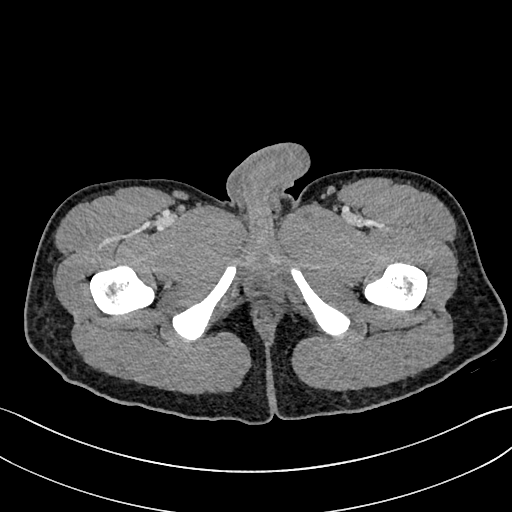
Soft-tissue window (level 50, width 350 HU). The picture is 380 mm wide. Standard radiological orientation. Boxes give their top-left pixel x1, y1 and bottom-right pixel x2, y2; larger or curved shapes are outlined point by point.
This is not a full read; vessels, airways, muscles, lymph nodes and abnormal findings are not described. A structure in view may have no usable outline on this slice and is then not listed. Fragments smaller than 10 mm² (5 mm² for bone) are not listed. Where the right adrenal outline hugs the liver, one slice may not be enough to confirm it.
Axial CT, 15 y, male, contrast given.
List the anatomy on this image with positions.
Right proximal femur: x1=90 y1=266 x2=153 y2=314. Left proximal femur at x1=364 y1=263 x2=427 y2=309. The other bones are at outline [231, 266, 235, 268, 234, 276, 227, 289, 213, 307, 207, 324, 200, 336, 193, 340, 189, 340, 181, 336, 173, 326, 173, 318, 202, 301, 216, 286, 226, 269]; outline [293, 269, 301, 273, 310, 288, 324, 303, 342, 313, 349, 320, 349, 324, 346, 330, 340, 334, 334, 335, 328, 333, 320, 326, 292, 275]. The skin surface is at outline [279, 143, 297, 144, 308, 155, 309, 166, 298, 184, 300, 186, 337, 172, 388, 168, 426, 176, 447, 190, 469, 223, 481, 265, 507, 315, 507, 328, 497, 345, 485, 356, 435, 385, 393, 403, 359, 413, 307, 419, 277, 418, 256, 425, 229, 420, 186, 419, 115, 403, 70, 383, 31, 348, 24, 330, 24, 306, 30, 273, 44, 229, 67, 198, 94, 184, 128, 179, 173, 180, 219, 197, 226, 191, 228, 178, 240, 163, 256, 151].